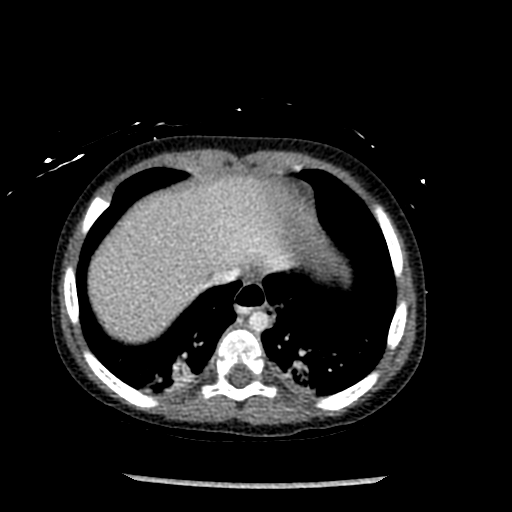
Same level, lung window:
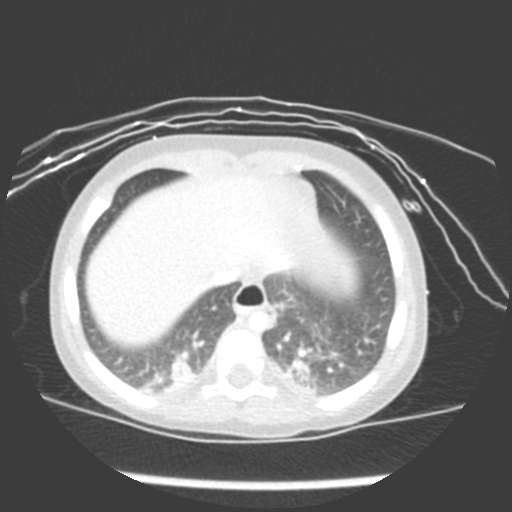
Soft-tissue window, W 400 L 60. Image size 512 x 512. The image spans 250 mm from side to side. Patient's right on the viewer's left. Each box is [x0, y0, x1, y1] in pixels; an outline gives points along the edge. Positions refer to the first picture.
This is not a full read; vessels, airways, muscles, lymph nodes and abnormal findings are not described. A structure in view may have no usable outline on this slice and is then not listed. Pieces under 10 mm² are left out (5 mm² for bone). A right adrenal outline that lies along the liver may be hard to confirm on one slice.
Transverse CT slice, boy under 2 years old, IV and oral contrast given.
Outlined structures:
Right lung: outline 151,168 176,170 184,176 135,199 90,254 84,287 98,328 109,341 121,348 144,348 158,342 208,290 232,283 239,286 231,304 235,318 222,331 203,363 192,366 189,352 183,350 175,354 167,371 156,371 143,384 134,386 113,373 88,344 80,319 77,275 88,233 110,206 117,188 135,174 with a hole 195,333 196,338 204,342 196,350 191,344; 21.2 cm²
Liver: outline 232,174 254,176 270,186 300,263 291,269 249,274 202,288 150,341 128,343 111,336 96,317 88,293 90,262 100,244 142,198; 52.5 cm²
Spinal canal: outline 237,363 246,365 251,370 252,373 251,381 244,387 234,386 230,384 228,381 228,371 231,366
Esophagus: outline 247,282 257,282 261,285 264,292 265,304 263,307 255,311 245,314 239,314 234,308 234,298 238,291; 1.9 cm²
Left lung: outline 306,169 328,172 363,200 385,240 396,285 395,309 381,358 360,380 331,394 319,393 299,368 295,371 283,369 267,356 261,336 274,320 268,308 256,302 257,288 271,278 305,274 317,281 335,283 344,288 351,282 351,268 347,260 322,225 314,191 300,176; 41.8 cm²
Bones: outline 69,268 73,273 77,297 77,319 75,322 72,321 69,316 64,295 64,281 67,270; [83, 197, 108, 231]; outline 87,353 90,354 120,381 141,394 151,398 156,403 149,407 142,407 131,403 119,395 95,374 86,360 85,354; outline 235,330 245,330 257,340 261,353 255,359 260,359 263,365 261,371 257,374 242,361 239,354 237,361 229,368 223,378 236,389 244,388 257,381 263,386 275,389 275,394 272,397 260,393 243,399 234,399 218,393 209,397 204,396 202,392 203,388 205,386 215,385 219,380 217,362 224,359 223,356 218,354 220,344 230,332; outline 372,374 377,375 373,384 349,404 339,409 325,409 318,406 318,404 322,400 355,385; outline 378,208 385,214 399,244 399,248 402,255 402,267 398,275 396,274 394,269 388,244 378,219 378,215 376,212; outline 402,303 405,305 406,312 403,333 397,344 392,347 388,343 389,330 394,315 398,307
Skin surface: outline 176,134 279,136 322,142 359,159 388,188 402,208 419,249 426,310 425,341 419,363 406,384 385,405 346,425 284,438 247,437 184,431 141,421 102,403 74,379 58,352 51,316 52,269 64,223 85,188 114,158 147,140